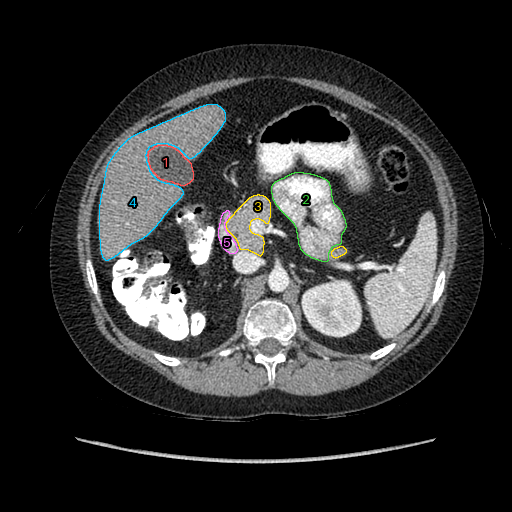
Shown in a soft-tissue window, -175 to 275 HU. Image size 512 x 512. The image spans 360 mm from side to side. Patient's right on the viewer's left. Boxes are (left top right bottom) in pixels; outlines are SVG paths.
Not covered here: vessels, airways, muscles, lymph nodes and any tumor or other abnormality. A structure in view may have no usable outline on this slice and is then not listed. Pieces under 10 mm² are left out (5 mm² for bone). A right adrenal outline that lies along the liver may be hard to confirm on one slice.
CT, axial slice, 13-year-old boy, IV and oral contrast given.
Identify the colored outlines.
1: gallbladder
2: small intestine
3: pancreas
4: liver
5: duodenum
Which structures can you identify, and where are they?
Liver: outline M206 104L220 106L225 112V121L194 157L188 158L177 147L167 143L154 144L146 151L151 173L162 182L180 187L183 194L146 236L105 260L100 250L99 204L108 162L131 136Z; 42.8 cm²
Large intestine: outline M138 242L148 243L171 254L170 272L185 291L187 312L200 311L206 319L198 335L171 341L127 315L111 289V269L119 256Z; outline M202 202L210 208L213 214L216 233L210 251L209 267L204 274L191 262L186 252L182 230L175 216V210L179 205Z; outline M385 145L400 146L408 157L409 186L405 192L400 195L392 192L376 163V155L378 151Z; 44.8 cm²
Gallbladder: outline M157 145H167L175 148L191 163L193 179L189 183L180 185L157 177L150 168L147 155L148 151Z; 6.8 cm²
Duodenum: outline M226 210H228L230 213L225 220L224 226L226 231L236 244L237 251L235 253H229L226 251L221 245L218 237L220 218L222 213Z; 2.2 cm²
Pancreas: outline M257 194L265 196L270 202V217L268 223L256 218L250 222L249 226L253 233L263 237V252L260 256L247 249H240L236 239L226 228V222L234 212L249 197Z; (331 246 346 258); 8.8 cm²
Stomach: outline M311 101L328 105L353 128L374 176L373 185L368 190L353 192L339 173L319 171L301 158L290 171L260 182L257 163L260 131L282 113Z; 33.5 cm²
Spinal canal: outline M268 337L278 339L282 346V348L271 357L266 356L258 347V344L263 339Z
Small intestine: outline M294 172L310 173L326 179L330 185L333 202L345 219L346 227L341 235V243L331 248L327 261L312 258L300 249L294 224L272 198V184Z; 21.1 cm²
Left kidney: outline M338 279L350 282L361 308L359 327L353 333L342 337L330 336L316 330L306 319L301 304L302 294L307 289Z; 13.7 cm²
Spleen: outline M426 211L432 212L437 232L436 263L429 294L412 320L396 335L384 339L374 327L366 308L364 284L376 274L390 271L396 266L412 242L420 218Z; 24.8 cm²
Bones: (86 261 97 293); (155 354 179 366); (220 350 229 355); outline M265 300L270 302L276 301L285 305L295 318V331L286 344L273 336L264 337L257 343L252 344L244 332V317L253 306Z; outline M259 353L267 357H273L281 353L285 357L283 361L278 362L275 365V374L272 381L268 378V371L266 366L263 363L257 362L255 360V357Z; (370 344 395 359); outline M441 272L444 273L443 289L437 300L433 302L432 297L435 283Z
Skin surface: outline M238 44H295L321 48L353 58L384 74L407 92L434 122L455 150L473 183L483 217V269L477 299L461 334L444 358L416 385L390 401L348 415L314 420L276 414L236 421L186 417L144 403L112 385L85 359L60 318L50 282V234L58 193L74 160L112 110L143 80L188 56Z